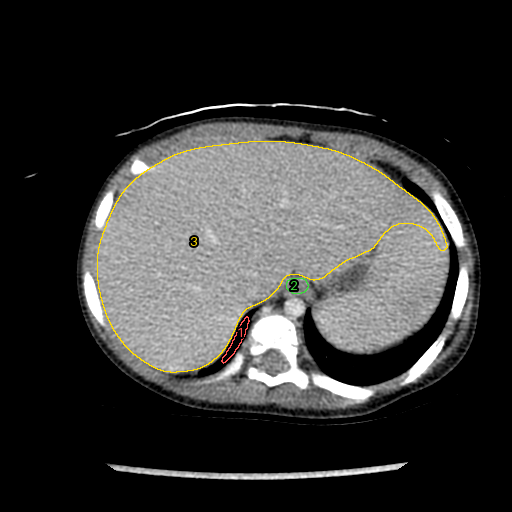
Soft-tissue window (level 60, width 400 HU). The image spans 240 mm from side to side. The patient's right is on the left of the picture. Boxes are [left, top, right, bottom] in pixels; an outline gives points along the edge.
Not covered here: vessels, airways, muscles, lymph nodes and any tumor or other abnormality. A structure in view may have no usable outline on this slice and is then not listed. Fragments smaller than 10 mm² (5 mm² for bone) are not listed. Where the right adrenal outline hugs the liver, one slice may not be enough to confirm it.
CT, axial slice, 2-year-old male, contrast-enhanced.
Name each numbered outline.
1: right lung
2: esophagus
3: liver
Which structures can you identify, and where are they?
Spinal canal at outline 271,350 281,352 287,360 287,365 285,369 277,374 267,373 261,367 262,356 264,353. Right lung at outline 246,316 248,317 249,321 247,324 247,328 245,330 245,334 234,353 223,363 221,361 222,357 226,353 236,334 238,327. Left lung: outline 453,254 457,261 457,278 447,316 430,345 406,369 374,383 348,383 329,375 320,366 306,342 304,331 306,317 311,319 320,337 343,354 375,356 395,350 418,337 438,310 450,277; [405, 182, 429, 202]. The esophagus is at [286, 278, 308, 293]. Liver at outline 248,141 307,144 335,150 364,162 432,213 447,247 440,250 432,236 418,225 394,225 373,248 346,260 322,278 313,280 298,274 287,275 268,298 242,313 225,348 208,364 187,371 157,369 123,344 106,316 97,280 97,253 106,222 124,189 162,160 194,148. The spleen is at outline 406,226 424,232 437,255 440,281 431,314 414,331 384,347 363,352 338,348 319,329 314,308 347,298 363,289 374,273 377,251 384,238 394,229. The stomach is at outline 360,256 367,256 372,261 373,265 369,278 361,287 342,296 327,297 319,292 319,284 322,280 347,262. Bones: outline 88,273 93,280 100,302 102,316 102,320 100,322 92,313 87,303 85,295 84,280 86,274; [95, 192, 112, 227]; [131, 160, 147, 173]; [229, 355, 241, 372]; outline 271,315 282,316 294,325 297,338 297,344 295,346 297,350 295,367 307,376 308,381 304,388 289,381 268,385 263,381 251,379 248,376 250,368 254,368 272,377 287,372 292,368 291,364 278,348 268,347 258,354 251,352 252,346 259,344 251,335 255,324 263,317; outline 315,375 329,378 343,384 369,390 371,392 363,400 357,401 354,398 348,398 335,394 316,384 313,379; outline 440,337 443,339 443,343 441,349 432,362 413,381 403,382 409,376 410,370 418,360; outline 435,194 438,194 449,205 455,214 461,227 463,245 459,245 455,241 445,224 435,202; outline 462,268 464,268 466,271 468,280 468,290 460,314 459,316 455,317 453,315 452,306 458,278. The skin surface is at outline 230,114 324,122 368,130 415,150 444,174 468,216 479,257 479,305 475,330 465,354 445,376 365,415 302,419 206,411 181,405 129,377 102,351 84,319 76,283 79,243 96,195 119,161 143,139 175,124.